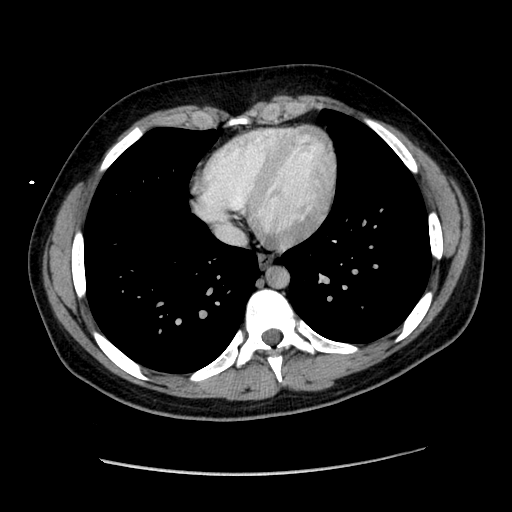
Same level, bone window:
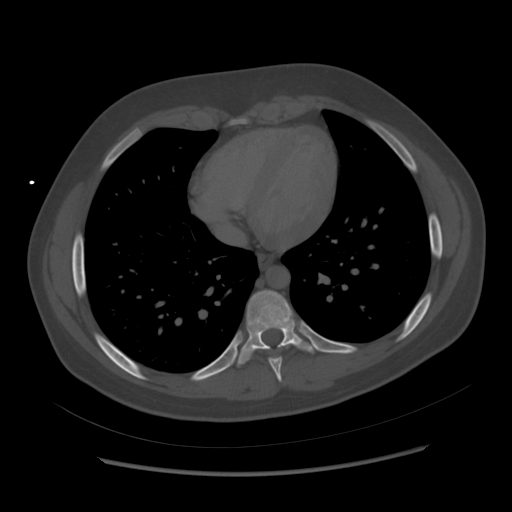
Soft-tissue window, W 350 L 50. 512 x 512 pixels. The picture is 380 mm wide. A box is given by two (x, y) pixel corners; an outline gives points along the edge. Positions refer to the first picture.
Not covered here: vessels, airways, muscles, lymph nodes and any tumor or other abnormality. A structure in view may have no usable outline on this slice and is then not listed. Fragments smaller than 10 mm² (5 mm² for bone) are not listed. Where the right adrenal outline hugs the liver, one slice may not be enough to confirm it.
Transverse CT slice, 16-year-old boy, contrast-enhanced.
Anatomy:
Spinal canal: (262, 329)-(280, 345). Right lung: outline (155, 128) (215, 130) (218, 133) (191, 172) (187, 183) (187, 205) (190, 213) (220, 242) (250, 250) (257, 259) (259, 270) (245, 302) (241, 321) (226, 347) (206, 365) (184, 373) (148, 367) (116, 346) (95, 319) (86, 291) (84, 228) (92, 199) (106, 171) with a hole (211, 285) (214, 287) (214, 292) (210, 296) (205, 296) (206, 289) with a hole (160, 299) (165, 303) (157, 308) (155, 303) with a hole (199, 309) (208, 311) (204, 320) (197, 316) with a hole (177, 317) (182, 319) (179, 326) (173, 322); 157.3 cm². Left lung: outline (324, 110) (333, 110) (355, 119) (394, 152) (413, 177) (427, 216) (431, 264) (423, 291) (396, 327) (363, 343) (325, 337) (297, 313) (290, 300) (290, 271) (280, 259) (286, 251) (307, 240) (332, 210) (338, 180) (338, 152) (322, 115) with a hole (364, 217) (368, 222) (362, 228) (360, 225) with a hole (373, 263) (380, 267) (374, 270) (370, 266) with a hole (353, 267) (360, 271) (356, 276) (349, 272) with a hole (318, 272) (327, 275) (330, 283) (319, 284) with a hole (330, 294) (334, 298) (327, 302) (325, 297); 116.9 cm². The heart is at outline (280, 123) (310, 123) (328, 134) (336, 158) (331, 207) (323, 221) (289, 249) (264, 252) (236, 247) (220, 239) (191, 212) (187, 197) (190, 178) (202, 156) (224, 134) (240, 128); 85.1 cm². Esophagus: (260, 256)-(271, 268). The bones are at (71, 234)-(85, 295); outline (96, 334) (108, 341) (136, 364) (139, 372) (146, 378) (141, 379) (133, 376) (116, 365) (99, 346) (95, 337); outline (136, 128) (140, 131) (141, 134) (127, 146) (109, 165) (103, 168) (102, 164) (109, 152); outline (263, 290) (276, 292) (283, 297) (292, 312) (291, 317) (295, 323) (293, 331) (303, 342) (311, 343) (298, 329) (301, 321) (318, 335) (334, 342) (351, 345) (355, 349) (350, 353) (331, 353) (315, 348) (311, 352) (293, 344) (278, 347) (284, 335) (280, 329) (270, 327) (261, 335) (262, 341) (269, 346) (269, 349) (253, 350) (249, 358) (239, 365) (236, 356) (233, 362) (222, 371) (202, 380) (192, 379) (197, 371) (222, 354) (238, 332) (241, 333) (241, 341) (237, 346) (237, 354) (240, 354) (249, 336) (246, 323) (248, 304) (254, 294); (230, 118)-(246, 124); (268, 356)-(281, 381); outline (368, 120) (384, 128) (405, 147) (416, 164) (416, 169) (414, 171) (406, 165) (391, 146) (367, 122); outline (426, 294) (430, 294) (431, 299) (427, 311) (420, 322) (405, 337) (396, 340) (404, 330) (404, 324) (406, 319); (429, 214)-(442, 257). Skin surface: outline (283, 64) (332, 66) (367, 79) (418, 116) (457, 158) (477, 191) (485, 228) (483, 275) (473, 315) (451, 343) (408, 371) (374, 389) (317, 409) (245, 421) (199, 421) (156, 415) (125, 405) (87, 384) (64, 365) (38, 311) (28, 274) (28, 250) (44, 201) (85, 132) (104, 111) (128, 94) (175, 78).